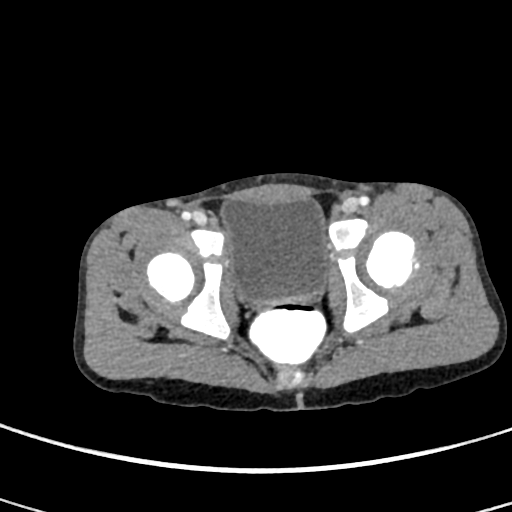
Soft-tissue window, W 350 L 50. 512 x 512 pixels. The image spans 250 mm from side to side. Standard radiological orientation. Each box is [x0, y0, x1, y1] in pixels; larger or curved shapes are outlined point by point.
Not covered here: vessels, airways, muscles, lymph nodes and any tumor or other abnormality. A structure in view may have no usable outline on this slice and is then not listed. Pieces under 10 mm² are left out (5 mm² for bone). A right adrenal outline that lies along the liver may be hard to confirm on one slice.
Pediatric CT, axial slice, boy, 5 years old, contrast given.
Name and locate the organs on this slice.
- Right femoral head: [147, 253, 193, 300]
- Urinary bladder: outline 232,197 264,201 312,197 318,203 324,216 326,242 325,286 319,299 251,302 239,296 232,279 227,232 220,214 222,204
- Rectum: outline 293,300 315,303 323,312 327,331 318,349 305,364 298,367 274,365 252,344 248,337 248,328 261,305
- Left femoral head: [367, 232, 419, 287]
- Other bones: outline 207,262 219,264 221,266 218,293 219,304 229,328 229,332 225,338 192,329 181,322 182,316 187,312 189,305 204,288 206,280 204,264; [191, 230, 223, 257]; [292, 371, 302, 383]; [329, 219, 367, 250]; outline 349,257 353,257 355,261 355,273 359,281 375,294 384,298 387,301 388,308 384,314 363,327 351,332 344,327 347,293 344,277 338,263 339,259 344,260
- Skin surface: outline 276,172 315,174 364,183 414,182 442,190 458,200 475,225 487,270 510,320 510,339 500,355 482,371 452,383 371,403 315,411 222,411 198,406 180,407 108,391 94,384 81,371 74,355 78,270 91,234 107,218 131,206